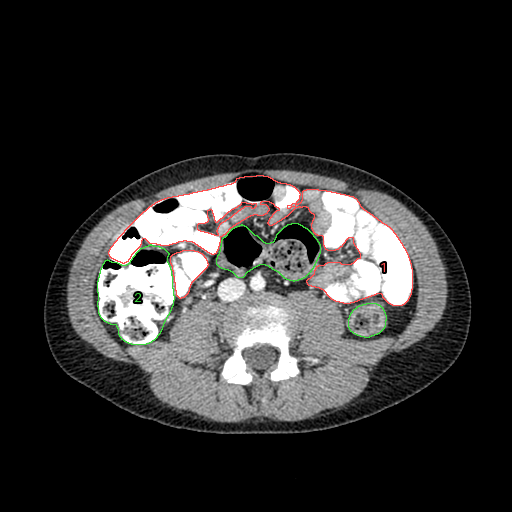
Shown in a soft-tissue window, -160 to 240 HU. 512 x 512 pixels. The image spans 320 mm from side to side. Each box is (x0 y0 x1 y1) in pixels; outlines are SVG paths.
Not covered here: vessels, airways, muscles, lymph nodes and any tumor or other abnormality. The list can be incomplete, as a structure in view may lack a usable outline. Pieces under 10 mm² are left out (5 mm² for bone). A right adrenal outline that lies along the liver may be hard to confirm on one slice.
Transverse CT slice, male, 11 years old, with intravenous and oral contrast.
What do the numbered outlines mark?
1: small intestine
2: large intestine
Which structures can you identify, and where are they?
Large intestine: outline M150 244L164 248L169 253L167 261L171 269L174 300L157 337L146 344H131L121 339L115 324L100 317L97 281L105 260L125 265L140 248Z; outline M291 223H298L307 228L320 244L319 256L305 277L289 280L264 264L254 267L243 277H237L231 271L216 264L221 240L232 228L242 224L264 242L269 243L284 226Z; outline M366 303H376L380 305L383 308L386 315L384 328L379 333L369 337L357 335L350 331L348 327V318L352 310L357 306Z
Small intestine: outline M256 175L294 186L300 193L297 204L306 189L326 190L356 198L365 210L393 230L405 248L412 268V289L408 300L402 305H392L377 293L343 303L331 299L322 289L308 285L306 280L316 266L327 262L350 264L360 254L352 237L338 249H325L323 237L311 228L314 215L305 206L296 207L269 225V218L279 209L268 201H262L260 203L269 208L267 213L251 215L231 227L220 237L214 254L191 241L160 245L143 238L128 261L122 263L109 256L108 251L117 238L155 202Z with a hole M242 202L256 205L253 208L244 206L221 222L217 235L197 228L199 223L208 221V210L212 211L217 222Z; outline M182 250H194L202 253L206 258L208 265L191 283L188 293L184 297L179 298L176 295L173 271L170 263V256Z
Bones: outline M270 307L281 309L287 314L288 324L285 328V334L289 338L287 343L288 354L296 360L295 364L298 372L287 379L273 380L271 373L277 367L281 350L276 345L257 341L240 351L246 365L245 371L251 376V380L246 384L229 383L222 375V372L225 363L234 354L238 346L236 343L237 338L251 322L259 319Z
Skin surface: outline M274 153L318 156L369 172L407 195L439 225L461 260L471 299L467 336L451 365L426 387L387 409L345 425L304 433L221 434L171 427L118 407L70 376L56 361L48 345L44 304L54 266L78 228L120 190L170 164L212 154L259 156Z